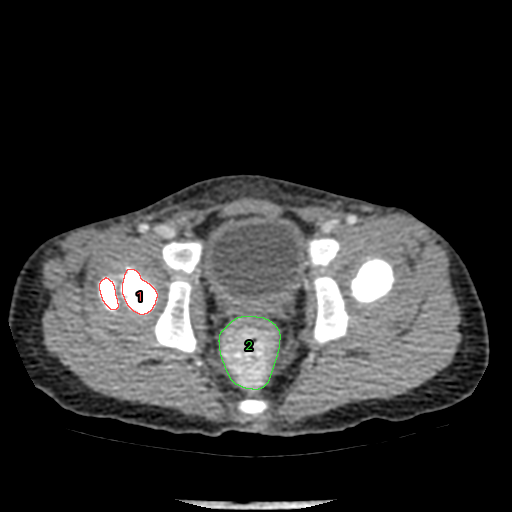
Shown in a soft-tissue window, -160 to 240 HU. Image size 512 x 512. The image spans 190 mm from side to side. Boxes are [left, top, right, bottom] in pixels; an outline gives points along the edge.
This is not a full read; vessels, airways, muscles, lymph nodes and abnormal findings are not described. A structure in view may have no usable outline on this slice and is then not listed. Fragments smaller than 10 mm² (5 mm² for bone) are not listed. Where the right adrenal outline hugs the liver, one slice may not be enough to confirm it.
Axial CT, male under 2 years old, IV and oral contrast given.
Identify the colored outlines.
1: right femoral head
2: rectum
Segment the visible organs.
- Right femoral head: [99, 277, 118, 309]; [122, 269, 157, 314]
- Urinary bladder: outline 262,217 290,220 298,228 304,248 303,273 298,289 288,301 271,308 224,303 213,294 206,279 204,257 208,241 213,232 225,223
- Rectum: outline 241,316 268,319 275,324 280,334 279,348 269,380 258,389 235,384 230,379 220,355 218,341 220,332 232,320
- Left femoral head: [351, 259, 393, 302]
- Other bones: [155, 281, 195, 352]; [163, 243, 200, 272]; [240, 400, 266, 413]; [310, 239, 338, 265]; [315, 277, 348, 341]
- Skin surface: outline 234,174 280,178 392,206 415,216 439,233 468,270 486,319 487,358 473,388 456,403 411,419 374,421 341,431 300,437 166,433 81,415 49,397 28,371 10,319 14,285 30,255 43,243 65,231 140,208 201,180